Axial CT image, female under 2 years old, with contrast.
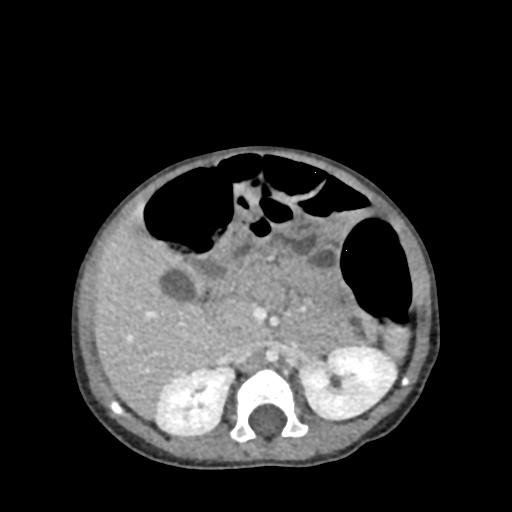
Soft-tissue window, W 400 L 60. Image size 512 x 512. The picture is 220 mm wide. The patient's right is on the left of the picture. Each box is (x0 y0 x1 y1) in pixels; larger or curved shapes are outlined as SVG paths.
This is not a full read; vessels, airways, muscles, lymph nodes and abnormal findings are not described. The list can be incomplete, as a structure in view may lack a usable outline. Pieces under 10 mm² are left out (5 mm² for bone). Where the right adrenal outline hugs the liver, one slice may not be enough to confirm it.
Outlined structures:
Liver: outline M138 204V225L143 234L192 270L202 288L200 295L198 282L188 270L179 265H169L156 277L157 291L178 304H199L208 324L233 345L213 363L180 372L166 380L157 393L149 420L134 412L111 385L98 356L92 322V293L100 255L113 231Z
Large intestine: outline M200 163L217 168L231 182L235 217L212 253L183 258L143 230L140 210L146 198L159 185Z; outline M369 216L391 222L407 253L416 298L415 325L412 329L376 325L359 308L340 276L338 256L342 241L356 222Z
Right kidney: outline M218 366L231 367L234 372V379L218 425L199 435H178L160 429L154 420V410L163 386L177 376L198 368Z
Gallbladder: (157 267 198 303)
Small intestine: outline M248 151L273 152L325 168L364 192L384 213L386 217L368 214L352 222L342 234L336 252L339 280L357 309L381 332L380 346L345 344L333 347L319 357H309L300 349L279 340L281 320L262 302L247 298L203 299L205 288L202 278L187 261L215 254L230 233L237 215L235 186L212 162L232 153Z
Duodenum: outline M219 300H225L227 302L225 308V319L228 325L242 334L255 338L254 341L242 344H235L228 340L212 326L206 317L205 305L208 302Z
Pancreas: (227 300 264 334)
Spinal canal: (251 405 284 436)
Left kidney: outline M358 345L375 347L386 353L395 362L398 376L388 391L364 412L342 420L325 419L310 407L298 371L313 360L324 361L332 350Z
Spleen: (383 327 410 365)
Skeleton: (111 402 121 413); outline M262 370L273 371L288 385L292 393L295 416L301 424L307 426V431L303 435L283 436L282 431L288 420L285 412L274 403L264 402L258 404L247 417V423L255 436L241 442L231 436L230 433L237 423L238 391L248 379Z
Outer skin contour: outline M242 147L304 150L353 171L399 209L419 237L433 270L439 308V347L421 393L409 412L390 431L352 453L326 463L241 469H192L162 463L119 441L94 416L76 381L70 343L72 294L82 259L102 223L127 196L164 169L189 158Z